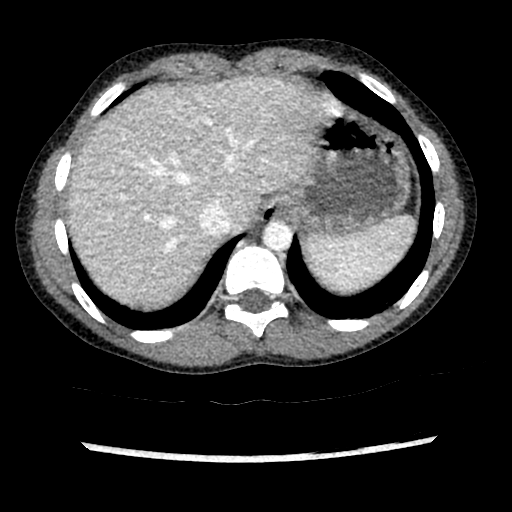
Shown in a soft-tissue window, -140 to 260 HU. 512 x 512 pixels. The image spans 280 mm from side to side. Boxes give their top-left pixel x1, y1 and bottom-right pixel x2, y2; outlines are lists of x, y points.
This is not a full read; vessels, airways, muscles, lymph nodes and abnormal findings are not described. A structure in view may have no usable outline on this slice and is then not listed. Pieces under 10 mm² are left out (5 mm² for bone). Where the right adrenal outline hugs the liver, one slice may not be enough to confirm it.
Axial CT, 9 y, boy, with intravenous contrast.
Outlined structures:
| Organ or tissue | Where |
|---|---|
| Vertebral canal | x1=239 y1=288 x2=268 y2=313 |
| Right lung | outline [234, 239, 234, 245, 227, 256, 221, 275, 205, 304, 190, 319, 167, 327, 138, 329, 113, 319, 87, 293, 76, 267, 77, 263, 90, 284, 118, 306, 126, 308, 129, 312, 138, 312, 142, 315, 155, 314, 177, 304, 187, 296, 198, 283, 215, 254] |
| Left lung | outline [326, 72, 340, 72, 390, 104, 417, 141, 431, 174, 433, 217, 425, 262, 398, 299, 392, 303, 383, 301, 381, 310, 363, 317, 329, 317, 313, 309, 290, 278, 288, 253, 296, 243, 309, 277, 332, 296, 355, 298, 368, 292, 404, 261, 416, 241, 422, 214, 422, 182, 418, 164, 404, 138, 336, 95, 324, 80] |
| Esophagus | x1=255 y1=192 x2=290 y2=223 |
| Liver | outline [244, 75, 286, 79, 310, 90, 332, 94, 342, 106, 326, 112, 316, 123, 310, 158, 299, 181, 287, 190, 275, 189, 263, 194, 248, 225, 214, 250, 193, 284, 180, 298, 149, 311, 120, 303, 92, 281, 71, 240, 67, 189, 80, 145, 108, 111, 141, 88, 156, 83, 195, 86] |
| Spleen | outline [403, 213, 415, 219, 413, 236, 401, 258, 380, 279, 355, 293, 338, 294, 314, 278, 304, 258, 305, 239, 310, 236, 348, 234] |
| Stomach | outline [335, 110, 357, 114, 397, 140, 409, 164, 407, 199, 399, 211, 350, 231, 303, 233, 287, 218, 292, 207, 290, 191, 302, 182, 310, 167, 318, 124] |
| Bone | x1=54 y1=153 x2=71 y2=190; x1=54 y1=219 x2=67 y2=253; outline [73, 283, 76, 283, 93, 303, 103, 319, 102, 322, 89, 314, 79, 302, 72, 289]; outline [120, 83, 123, 86, 123, 89, 120, 93, 97, 115, 92, 115, 91, 111, 95, 103, 105, 92, 116, 84]; x1=131 y1=330 x2=172 y2=343; x1=225 y1=246 x2=283 y2=294; outline [274, 302, 279, 302, 283, 304, 287, 310, 287, 315, 272, 319, 266, 324, 261, 335, 259, 336, 257, 336, 245, 324, 232, 319, 228, 319, 225, 316, 225, 309, 230, 304, 236, 304, 242, 311, 255, 314, 270, 309]; x1=329 y1=320 x2=368 y2=331; outline [361, 74, 373, 78, 386, 87, 395, 100, 393, 102, 390, 102, 374, 92, 362, 81]; outline [424, 271, 428, 273, 428, 277, 424, 286, 409, 304, 401, 308, 399, 302, 404, 298, 412, 284]; outline [420, 135, 429, 140, 438, 155, 439, 166, 436, 171, 432, 169, 424, 154, 418, 138]; x1=433 y1=203 x2=444 y2=237 |
| Body surface (skin) | outline [284, 38, 330, 40, 367, 53, 407, 86, 450, 133, 471, 174, 476, 219, 465, 260, 447, 290, 423, 317, 400, 334, 358, 355, 322, 365, 249, 365, 215, 373, 174, 373, 109, 353, 75, 335, 33, 292, 24, 275, 16, 245, 15, 222, 20, 195, 44, 144, 93, 80, 113, 62, 131, 52, 159, 44, 243, 44] |